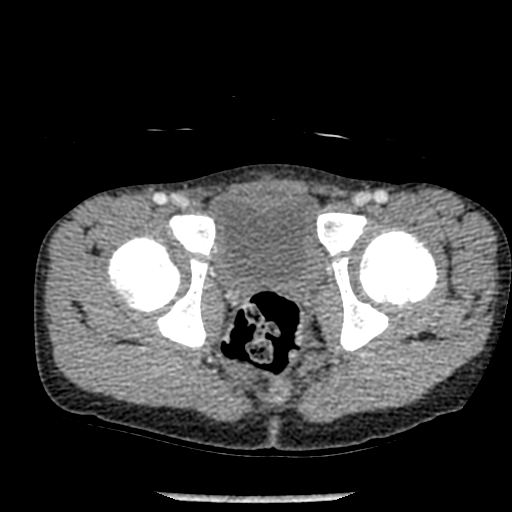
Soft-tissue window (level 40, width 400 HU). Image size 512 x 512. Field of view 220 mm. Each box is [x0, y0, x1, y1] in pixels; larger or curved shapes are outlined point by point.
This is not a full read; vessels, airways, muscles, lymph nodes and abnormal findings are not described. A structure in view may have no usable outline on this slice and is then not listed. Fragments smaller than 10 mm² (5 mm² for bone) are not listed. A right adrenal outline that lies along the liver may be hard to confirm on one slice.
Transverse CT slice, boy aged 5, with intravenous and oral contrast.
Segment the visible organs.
The urinary bladder is at outline 219,194 314,196 317,203 316,269 302,279 287,282 233,282 226,279 219,267 216,219 212,208 212,199; 16.1 cm². Rectum at outline 264,288 283,292 304,307 307,336 300,357 285,375 275,381 260,382 242,379 228,372 218,361 217,345 240,301 249,293; 12.1 cm². The right femoral head is at outline 133,238 145,238 161,245 179,275 174,295 163,305 146,311 135,310 128,306 115,291 109,277 109,263 112,255; 7.3 cm². The left femoral head is at outline 393,231 407,232 416,237 429,252 435,267 434,286 423,298 412,303 394,305 377,301 368,295 360,281 360,264 368,246 380,235; 8.3 cm². Other bones: outline 192,259 207,264 200,296 200,315 206,334 201,345 190,347 163,335 159,330 157,321 188,292 192,276 190,262; [169, 214, 214, 255]; [317, 212, 366, 255]; outline 342,258 347,258 349,284 356,299 381,312 388,319 388,325 383,331 353,350 345,349 340,341 343,323 343,303 332,264 334,262 337,263. Skin surface at outline 253,164 293,164 361,179 434,184 473,200 497,220 510,236 510,304 488,361 462,404 445,415 381,439 334,449 280,451 226,449 174,439 73,413 49,396 40,379 35,356 34,276 38,253 50,228 73,207 100,192 137,184 186,180.